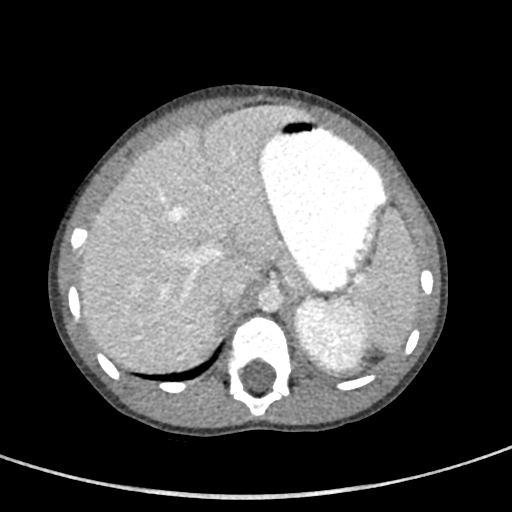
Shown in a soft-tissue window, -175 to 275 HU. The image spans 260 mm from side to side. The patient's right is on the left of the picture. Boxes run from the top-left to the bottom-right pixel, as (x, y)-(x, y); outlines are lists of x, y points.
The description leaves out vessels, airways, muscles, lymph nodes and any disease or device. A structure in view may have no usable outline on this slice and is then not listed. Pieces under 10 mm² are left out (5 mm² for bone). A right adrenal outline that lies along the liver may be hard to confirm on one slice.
Pediatric CT, axial slice, 4 y, boy, with contrast.
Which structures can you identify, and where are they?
- Spinal canal: (240, 360)-(275, 392)
- Liver: outline (264, 105) (290, 106) (315, 118) (298, 118) (278, 124) (264, 137) (255, 157) (259, 184) (282, 242) (278, 259) (243, 291) (229, 326) (201, 363) (170, 372) (140, 372) (120, 367) (102, 352) (90, 335) (80, 300) (82, 259) (100, 208) (134, 162) (164, 136) (208, 116)
- Spleen: outline (391, 205) (401, 215) (413, 242) (419, 268) (419, 289) (416, 314) (406, 338) (399, 347) (386, 352) (373, 344) (372, 327) (367, 314) (347, 294) (366, 276) (374, 258) (382, 218)
- Stomach: outline (298, 120) (321, 122) (352, 144) (377, 168) (388, 190) (389, 200) (379, 222) (371, 256) (345, 286) (333, 294) (317, 291) (299, 272) (282, 240) (258, 174) (258, 154) (266, 137) (278, 126)
- Pancreas: outline (284, 250) (288, 254) (299, 275) (310, 288) (311, 291) (309, 293) (299, 296) (294, 294) (290, 289) (277, 265)
- Left kidney: outline (311, 296) (344, 297) (360, 307) (367, 317) (371, 332) (369, 350) (362, 368) (355, 374) (348, 377) (328, 375) (312, 365) (304, 354) (294, 332) (294, 323) (299, 304)
- Bones: (68, 287)-(79, 319); (71, 228)-(87, 248); (97, 353)-(119, 379); (160, 382)-(185, 392); outline (256, 317) (272, 321) (283, 332) (290, 364) (286, 380) (287, 395) (282, 395) (279, 399) (274, 400) (260, 415) (254, 415) (245, 403) (235, 399) (230, 393) (231, 375) (229, 372) (229, 364) (234, 350) (232, 343) (236, 331) (240, 326) with a hole (255, 357) (265, 360) (276, 371) (274, 390) (260, 399) (253, 398) (242, 389) (237, 375) (237, 370); (338, 375)-(374, 390); (405, 330)-(418, 353); (420, 270)-(432, 294)
- Skin surface: outline (222, 84) (294, 88) (326, 98) (352, 112) (390, 146) (437, 224) (447, 261) (447, 307) (441, 332) (409, 384) (392, 401) (367, 417) (324, 431) (254, 430) (212, 437) (168, 433) (136, 421) (112, 406) (83, 375) (58, 334) (48, 296) (48, 264) (56, 228) (70, 198) (109, 147) (138, 119) (182, 94)